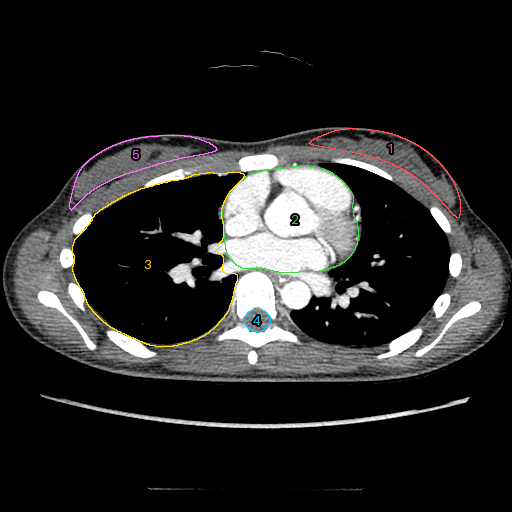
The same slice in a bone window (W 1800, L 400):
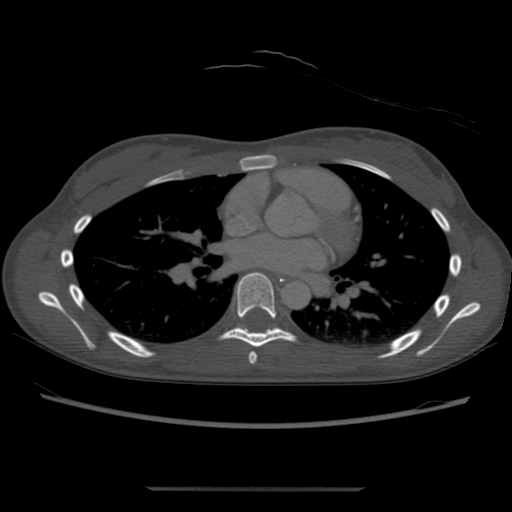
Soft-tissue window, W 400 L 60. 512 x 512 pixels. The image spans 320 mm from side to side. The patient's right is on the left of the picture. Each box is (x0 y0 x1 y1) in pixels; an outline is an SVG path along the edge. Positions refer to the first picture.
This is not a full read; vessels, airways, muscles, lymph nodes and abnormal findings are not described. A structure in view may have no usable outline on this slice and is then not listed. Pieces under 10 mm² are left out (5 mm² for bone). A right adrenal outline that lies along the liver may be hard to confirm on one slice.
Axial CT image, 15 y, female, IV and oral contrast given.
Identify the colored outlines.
1: left breast
2: heart
3: right lung
4: vertebral canal
5: right breast
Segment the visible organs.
- Right breast: outline M158 135L191 136L209 142L217 149L126 173L98 186L71 210L69 208L77 174L90 158L117 143Z
- Right lung: outline M206 172L244 174L227 195L221 209L223 238L217 251L223 256L222 270L237 274L227 313L205 335L173 346L149 345L110 327L88 306L76 282L72 271L74 239L95 213L118 198L140 188Z
- Heart: outline M301 165L332 172L351 191L358 227L355 249L344 262L319 271L278 272L236 265L228 257L224 243L222 211L227 194L251 173Z
- Vertebral canal: (244 309 270 332)
- Esophagus: (272 275 289 288)
- Left lung: outline M331 164L353 166L388 180L426 209L445 236L449 260L441 291L415 323L393 337L371 341L365 338L367 332L364 330L360 339H335L330 335L320 338L307 333L292 318L294 311L303 310L310 304L317 311L320 306L314 300L320 299L329 301L330 310H347L358 320L379 318L375 313L350 306L363 290L373 294L377 290L366 279L355 281L333 272L358 250L363 222L361 204L350 186L329 168Z with a hole M377 252L386 262L371 268V256Z
- Left breast: outline M346 128L392 133L426 150L443 166L455 184L460 199L459 217L453 215L418 179L391 163L368 155L309 143L318 136Z
- Bone: outline M41 291L51 292L57 297L64 310L77 322L93 343V348L87 346L78 329L61 311L56 308L47 306L39 300L38 294Z; (60 249 73 267); (68 284 83 308); (74 214 90 233); outline M110 331L118 332L137 341L153 354L149 357H139L133 355L121 348L110 339L108 335Z; (149 170 183 184); outline M239 325L245 327L251 332H262L269 328L278 327L291 333L295 337V340L288 341L284 339H277L258 347H253L239 339L220 338L223 333Z; (234 272 275 317); (240 154 277 171); (248 351 257 363); outline M346 158L375 166L388 174L389 177H384L362 167L352 165L349 163H344L341 161L342 159Z; outline M416 329H419L421 332L418 338L410 346L395 355L381 357L389 350L390 344L395 339Z; outline M470 302H477L479 304V309L473 314L466 317H462L452 323L430 349L423 354L418 355L417 352L419 350L431 344L438 337L454 314Z; (431 208 449 231); (434 294 449 316); (450 254 461 275)
- Body surface (skin): outline M336 126L390 132L425 149L450 174L477 216L510 250V298L501 324L493 337L470 357L429 375L386 383L221 385L149 381L109 375L65 359L35 341L12 314L1 292L2 259L19 232L53 201L71 176L101 150L122 140L155 134H187L253 142Z